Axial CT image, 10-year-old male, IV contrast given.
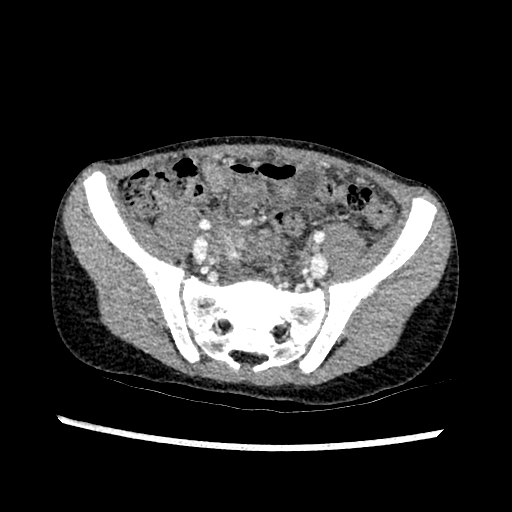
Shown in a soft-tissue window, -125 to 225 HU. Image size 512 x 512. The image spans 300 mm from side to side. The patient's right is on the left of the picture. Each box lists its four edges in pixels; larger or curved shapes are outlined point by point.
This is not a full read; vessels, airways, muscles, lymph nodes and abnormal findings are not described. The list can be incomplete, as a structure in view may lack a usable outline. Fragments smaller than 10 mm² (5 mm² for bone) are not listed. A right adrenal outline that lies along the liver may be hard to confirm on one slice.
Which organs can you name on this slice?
Small intestine and large intestine.
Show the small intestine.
Outline (204, 157) (219, 164) (241, 162) (257, 165) (263, 161) (315, 164) (323, 171) (323, 177) (315, 190) (313, 201) (321, 204) (325, 212) (312, 217) (302, 206) (272, 205) (269, 198) (276, 194) (276, 190) (268, 180) (264, 198) (247, 214) (236, 215) (228, 206) (229, 192) (212, 191) (204, 179) (201, 167); outline (219, 223) (240, 227) (248, 232) (241, 246) (238, 268) (231, 267) (226, 257) (218, 254) (215, 250) (214, 232) (216, 225); outline (263, 228) (271, 230) (286, 240) (287, 248) (281, 259) (275, 261) (271, 258) (272, 249) (269, 243) (258, 235) (259, 230).
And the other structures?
- Large intestine: outline (184, 155) (191, 157) (200, 168) (199, 176) (205, 186) (203, 199) (193, 203) (166, 202) (158, 212) (147, 217) (139, 216) (131, 211) (122, 194) (125, 180) (138, 169) (161, 168); outline (250, 238) (259, 238) (268, 244) (270, 248) (270, 253) (265, 259) (253, 261) (246, 258) (243, 251) (243, 246) (246, 241); outline (280, 209) (292, 210) (301, 215) (305, 222) (305, 229) (300, 235) (288, 235) (283, 232) (277, 231) (272, 227) (269, 221) (270, 214) (273, 211); outline (325, 179) (330, 179) (337, 186) (347, 182) (355, 182) (371, 188) (379, 200) (391, 208) (392, 214) (388, 222) (382, 227) (376, 228) (372, 226) (362, 214) (349, 211) (336, 200) (329, 203) (321, 201) (316, 193) (318, 187)
- Bones: outline (96, 171) (105, 176) (106, 187) (126, 229) (150, 256) (180, 268) (186, 280) (193, 276) (208, 285) (222, 287) (250, 280) (292, 293) (322, 291) (325, 311) (320, 329) (329, 310) (328, 291) (368, 274) (384, 259) (405, 226) (413, 199) (428, 201) (436, 211) (423, 241) (408, 259) (359, 301) (316, 368) (305, 372) (299, 364) (309, 352) (319, 329) (304, 344) (304, 351) (298, 357) (259, 371) (253, 369) (268, 360) (267, 354) (231, 349) (227, 354) (239, 364) (235, 369) (209, 355) (196, 341) (196, 333) (187, 323) (198, 359) (191, 362) (180, 352) (155, 290) (143, 270) (107, 237) (90, 211) (83, 183) with a hole (181, 284) (188, 312) (187, 322) (178, 295) with a hole (217, 318) (226, 318) (233, 325) (233, 330) (224, 336) (216, 335) (209, 328) with a hole (285, 321) (291, 323) (293, 340) (276, 344) (269, 331)
- Skin surface: outline (218, 136) (269, 136) (322, 144) (420, 182) (441, 198) (457, 241) (458, 296) (445, 341) (418, 376) (399, 387) (360, 400) (310, 406) (111, 374) (86, 365) (70, 352) (58, 333) (52, 314) (50, 248) (56, 212) (71, 182) (84, 168) (101, 160)